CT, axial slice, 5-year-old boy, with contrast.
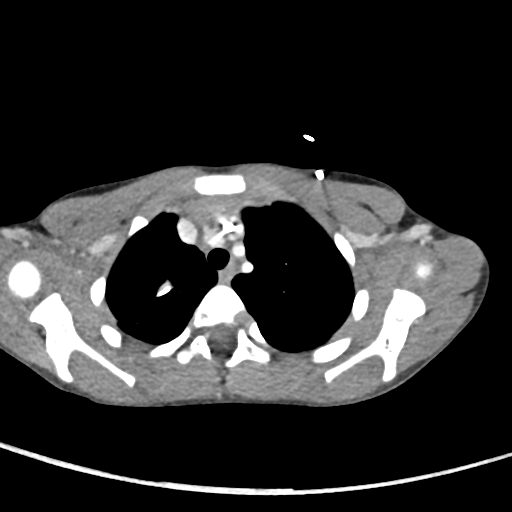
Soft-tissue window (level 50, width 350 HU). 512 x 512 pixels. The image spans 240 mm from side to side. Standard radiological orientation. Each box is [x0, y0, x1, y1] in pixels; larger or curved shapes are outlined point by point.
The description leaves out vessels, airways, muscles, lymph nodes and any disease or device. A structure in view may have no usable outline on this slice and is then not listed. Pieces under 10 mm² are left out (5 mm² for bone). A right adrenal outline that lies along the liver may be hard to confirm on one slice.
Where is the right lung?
Outline 163,214 175,217 175,233 179,240 202,254 216,278 193,308 183,328 170,339 157,342 137,337 121,325 122,321 110,306 107,291 112,269 128,243 with a hole 169,275 181,293 174,290 170,298 163,296 150,301 155,289; 18.7 cm².
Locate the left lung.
Outline 275,204 291,206 314,222 343,259 351,280 351,304 343,320 323,341 304,349 282,349 273,345 262,334 238,292 238,277 251,274 255,268 246,252 246,211 271,208; 26.7 cm².
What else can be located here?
Spinal canal: [208, 325, 237, 355]
Thymus: [184, 196, 242, 223]; 2.3 cm²
Esophagus: [220, 262, 235, 283]
Bones: [9, 262, 39, 297]; outline 54,293 60,296 61,301 70,313 75,332 81,340 118,369 132,376 134,382 131,386 97,360 78,349 73,349 67,359 67,370 72,378 71,381 66,381 58,375 55,364 46,350 45,328 40,323 30,320 30,315 34,309; [90, 277, 105, 305]; [101, 325, 120, 347]; [129, 216, 147, 234]; [151, 328, 189, 357]; [177, 336, 210, 363]; [194, 285, 243, 326]; [195, 175, 245, 194]; outline 240,330 243,330 246,337 255,346 267,353 268,359 265,362 259,362 252,359 243,359 233,366 229,366 226,364 231,359 233,353 238,346 238,332; [249, 322, 264, 343]; outline 344,338 349,338 349,343 347,347 339,355 333,359 324,362 318,362 314,360 314,353 318,349; outline 396,289 406,290 418,296 423,302 425,310 409,325 405,341 396,358 393,377 388,380 383,379 384,360 379,354 372,354 327,381 325,373 328,370 347,361 368,347 377,338 382,329 386,310; [334, 234, 354, 264]; [352, 290, 368, 320]; [417, 265, 428, 276]
Skin surface: outline 249,162 340,170 369,176 394,189 427,218 470,239 480,248 488,266 485,294 471,320 440,353 402,384 371,399 334,407 239,403 114,407 63,391 1,352 1,224 29,218 61,196 89,186 173,166